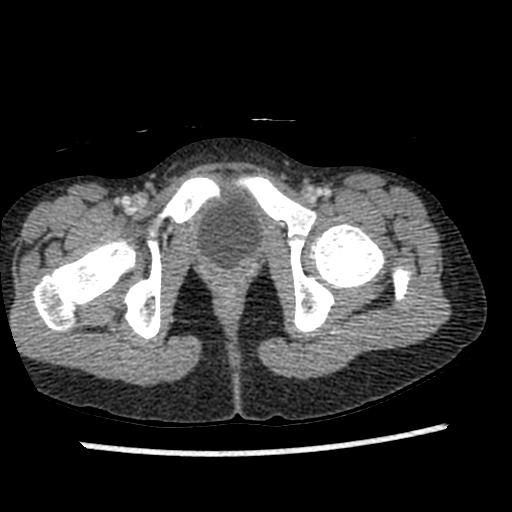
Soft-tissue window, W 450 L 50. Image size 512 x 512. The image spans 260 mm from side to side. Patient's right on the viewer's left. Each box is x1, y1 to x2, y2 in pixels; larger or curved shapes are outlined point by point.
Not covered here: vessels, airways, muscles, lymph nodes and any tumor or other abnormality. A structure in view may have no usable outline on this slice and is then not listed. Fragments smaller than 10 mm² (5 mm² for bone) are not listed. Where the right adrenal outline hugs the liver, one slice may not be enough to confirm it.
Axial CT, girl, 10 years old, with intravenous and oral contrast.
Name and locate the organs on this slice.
Right proximal femur at outline [111, 242, 126, 243, 135, 252, 135, 261, 100, 294, 87, 302, 74, 305, 75, 323, 70, 328, 57, 331, 52, 329, 43, 319, 34, 299, 35, 286, 56, 268, 75, 262]; about 11.7 cm² on this slice. Urinary bladder: outline [229, 192, 243, 193, 256, 204, 265, 223, 266, 243, 259, 257, 250, 265, 231, 273, 217, 273, 196, 259, 190, 242, 190, 229, 194, 216, 207, 200]; about 12.8 cm² on this slice. The uterus and cervix are at outline [198, 266, 211, 274, 220, 276, 230, 276, 237, 274, 252, 266, 254, 266, 256, 269, 250, 279, 242, 285, 225, 284, 218, 287, 213, 287, 197, 271, 196, 268]; about 1.7 cm² on this slice. Rectum at x1=214 y1=287 x2=244 y2=325; about 2.5 cm² on this slice. The left proximal femur is at outline [338, 225, 350, 225, 358, 229, 375, 244, 383, 256, 384, 262, 381, 268, 360, 285, 342, 286, 327, 281, 320, 274, 312, 258, 312, 246, 316, 240, 324, 232]; x1=394 y1=269 x2=408 y2=299; about 9.5 cm² on this slice. Other bones: outline [150, 242, 154, 242, 157, 246, 161, 265, 159, 292, 160, 323, 157, 332, 152, 337, 144, 337, 133, 329, 126, 318, 127, 305, 125, 297, 132, 286, 146, 279, 150, 274, 152, 266]; outline [191, 178, 210, 179, 217, 186, 218, 192, 215, 195, 206, 198, 188, 219, 182, 222, 178, 222, 170, 215, 165, 214, 164, 211, 180, 187]; outline [250, 178, 268, 180, 286, 197, 315, 215, 308, 232, 300, 237, 303, 244, 299, 260, 303, 273, 322, 285, 333, 297, 333, 302, 323, 322, 310, 331, 299, 329, 294, 322, 296, 299, 290, 263, 291, 237, 288, 227, 285, 222, 273, 218, 262, 207, 245, 183]. Outer skin contour: outline [216, 137, 263, 142, 297, 160, 317, 166, 379, 168, 405, 176, 427, 189, 459, 230, 481, 278, 486, 316, 478, 336, 445, 366, 401, 391, 353, 411, 317, 421, 232, 420, 212, 425, 185, 425, 129, 419, 95, 409, 69, 407, 46, 397, 33, 381, 20, 355, 1, 300, 1, 217, 20, 197, 47, 182, 72, 176, 132, 176, 151, 168, 191, 142].